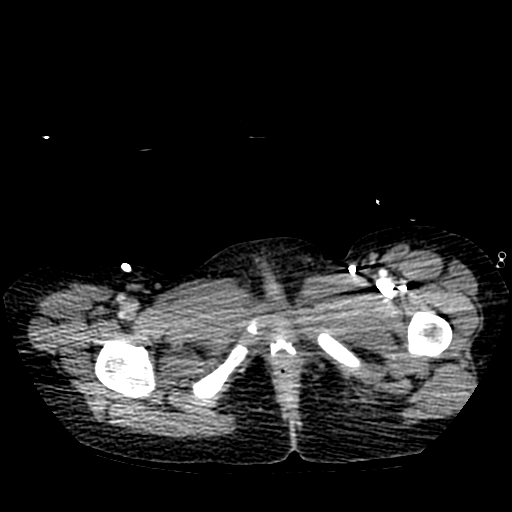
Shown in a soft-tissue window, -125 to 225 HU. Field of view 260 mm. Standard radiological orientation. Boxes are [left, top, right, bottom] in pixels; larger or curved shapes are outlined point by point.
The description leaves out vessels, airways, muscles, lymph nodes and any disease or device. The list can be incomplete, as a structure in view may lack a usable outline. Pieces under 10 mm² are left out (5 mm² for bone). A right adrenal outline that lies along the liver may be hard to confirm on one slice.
Axial CT image, girl aged 5, IV contrast given.
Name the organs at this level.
Right proximal femur, rectum and left proximal femur.
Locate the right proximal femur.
Outline 107,342 118,342 145,349 154,381 154,388 150,393 145,395 122,393 109,388 98,378 95,371 96,362 104,344; 6.5 cm².
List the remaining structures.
Rectum: [274, 357, 294, 377]
Left proximal femur: [408, 311, 452, 356]; 4.2 cm²
Other bones: outline 239,345 244,347 247,351 242,359 227,375 221,388 214,394 213,397 198,397 194,393 193,386 224,363 232,351; outline 322,333 326,333 341,344 355,357 358,364 355,366 347,366 330,355 320,345 318,341 318,337
Skin surface: outline 413,224 446,230 476,244 497,265 510,290 510,299 483,372 461,408 424,447 392,459 341,465 304,459 286,459 269,465 178,465 139,461 95,449 83,443 42,396 22,358 4,303 8,289 16,280 44,266 118,264 127,270 133,264 161,272 184,272 234,244 276,236 297,238 325,254 338,256 367,234